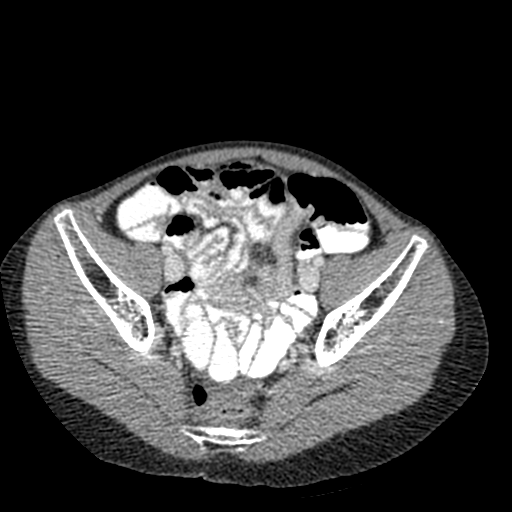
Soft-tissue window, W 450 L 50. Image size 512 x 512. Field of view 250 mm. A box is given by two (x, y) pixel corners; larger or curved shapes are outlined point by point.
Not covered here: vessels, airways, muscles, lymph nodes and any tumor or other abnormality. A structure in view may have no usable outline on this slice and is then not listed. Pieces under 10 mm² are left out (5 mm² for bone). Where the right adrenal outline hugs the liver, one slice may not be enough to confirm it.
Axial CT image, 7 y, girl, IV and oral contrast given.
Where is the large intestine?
Outline (230, 158) (259, 159) (335, 178) (355, 193) (367, 220) (345, 225) (331, 221) (311, 205) (300, 206) (291, 200) (277, 203) (265, 198) (255, 199) (233, 187) (225, 194) (197, 186) (192, 190) (172, 193) (156, 181) (148, 183) (158, 170) (168, 165).
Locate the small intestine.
Outline (147, 185) (157, 186) (170, 196) (200, 191) (226, 197) (233, 192) (247, 200) (268, 202) (273, 206) (293, 205) (321, 215) (335, 227) (358, 228) (367, 224) (367, 243) (352, 255) (331, 253) (326, 257) (317, 289) (316, 313) (271, 373) (258, 378) (218, 379) (193, 365) (167, 323) (160, 248) (154, 242) (128, 239) (116, 223) (115, 213) (119, 204).
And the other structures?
- Rectum: outline (198, 379) (223, 383) (230, 383) (236, 380) (250, 380) (257, 383) (260, 392) (253, 413) (249, 418) (235, 423) (220, 424) (205, 420) (194, 407) (189, 395) (189, 387)
- Bones: outline (65, 209) (72, 211) (78, 228) (101, 260) (126, 286) (147, 302) (155, 328) (150, 347) (139, 351) (130, 347) (76, 274) (54, 221); outline (193, 425) (197, 425) (204, 428) (224, 427) (234, 428) (237, 430) (253, 429) (256, 431) (260, 430) (265, 433) (263, 439) (251, 443) (219, 443) (207, 439) (203, 439) (201, 442) (198, 442) (185, 431) (185, 428) (189, 428); outline (414, 235) (423, 238) (427, 247) (393, 305) (342, 358) (322, 366) (317, 360) (315, 345) (326, 316) (362, 292) (380, 276) (401, 254)
- Skin surface: outline (225, 140) (285, 143) (333, 162) (428, 227) (472, 287) (487, 332) (487, 358) (481, 375) (454, 413) (421, 442) (390, 461) (354, 475) (293, 488) (230, 485) (141, 473) (110, 463) (85, 446) (60, 420) (31, 377) (1, 300) (1, 256) (41, 214) (61, 200) (178, 150)